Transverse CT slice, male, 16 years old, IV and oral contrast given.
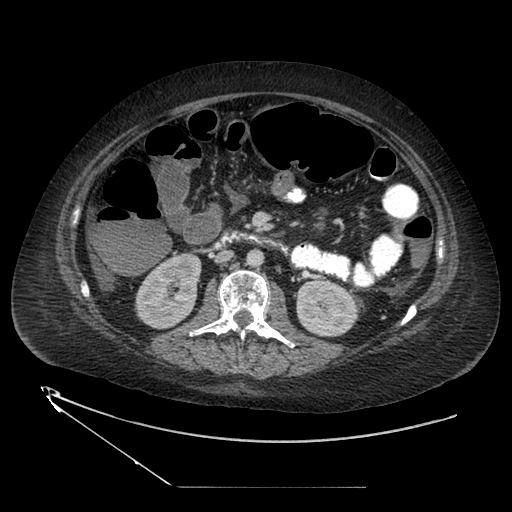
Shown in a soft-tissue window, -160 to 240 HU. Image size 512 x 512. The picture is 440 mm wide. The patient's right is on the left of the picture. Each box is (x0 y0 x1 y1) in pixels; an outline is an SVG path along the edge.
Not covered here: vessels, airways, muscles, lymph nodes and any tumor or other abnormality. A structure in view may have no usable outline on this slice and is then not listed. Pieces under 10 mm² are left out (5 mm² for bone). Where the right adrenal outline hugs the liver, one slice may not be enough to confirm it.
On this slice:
[{"structure": "large intestine", "location": ["outline M128 155L141 158L151 171L171 248L143 271L123 276L111 271L92 248L87 234V219L103 206L100 194L102 180L118 159Z", "outline M291 100L315 104L370 130L375 138V148L369 160L356 171L323 184L309 182L295 168L279 171L272 168L249 142L246 125L258 110Z", "outline M420 211L428 213L431 217L433 223V240L431 249L425 261L419 267H412L410 265L409 246L403 231L405 223Z"]},
{"structure": "right kidney", "location": ["outline M181 253L194 254L200 260L195 303L191 311L173 326L164 329L151 327L138 316L136 310L138 289L158 265Z"]},
{"structure": "small intestine", "location": ["outline M203 107L214 108L222 122L241 120L244 135L241 149L231 154L225 152L219 133L201 143L203 157L190 175V186L183 203L192 212L207 202L217 203L221 226L211 241L190 243L173 233L168 225L158 182L143 141L155 126L179 125L191 111Z", "outline M287 172H293L294 182L298 185L303 186L306 190V197L300 204L285 203L279 201L274 198L270 193L269 186L272 177L277 173Z", "outline M380 144L394 150L398 158L397 177L411 184L419 197L417 208L401 225L404 246L397 262L370 287H359L312 269L293 268L288 258L293 247L300 242L312 241L331 252L345 254L353 262H362L372 240L390 229V216L380 200L389 183L373 180L367 170Z"]},
{"structure": "duodenum", "location": ["outline M226 230H239L251 232L278 242L289 243L291 246L287 254H283L275 249L268 247L241 241L232 242L222 247L212 249L206 252L194 251L195 249L203 248L210 245Z"]},
{"structure": "spinal canal", "location": ["outline M241 309L249 310L253 316L252 321L245 326H241L233 319L234 313Z"]},
{"structure": "left kidney", "location": ["outline M316 280L328 281L341 286L353 299L357 308V317L346 332L325 337L311 333L301 325L296 309L298 289L304 283Z"]},
{"structure": "bones", "location": ["(82 282 88 295)", "outline M238 270L254 272L264 278L270 302L264 313V320L293 343V347L274 337L260 336L254 330L247 329L246 327L254 320V317L246 308H242L234 314L233 319L237 324L235 330L230 328L219 334L212 331L189 334L191 331L221 317L223 311L218 299L219 288L226 276Z", "outline M413 305L415 306L416 310L415 314L403 324L401 322L402 320L405 317L409 308Z", "(438 247 442 260)"]},
{"structure": "skin surface", "location": ["outline M232 60L305 62L353 74L397 98L429 129L475 203L491 244L499 278V318L495 334L482 357L467 373L416 397L383 407L333 415L286 413L266 408L192 405L153 397L103 379L54 367L38 358L22 342L10 309L14 269L34 211L64 158L112 107L136 90L180 70Z"]}]